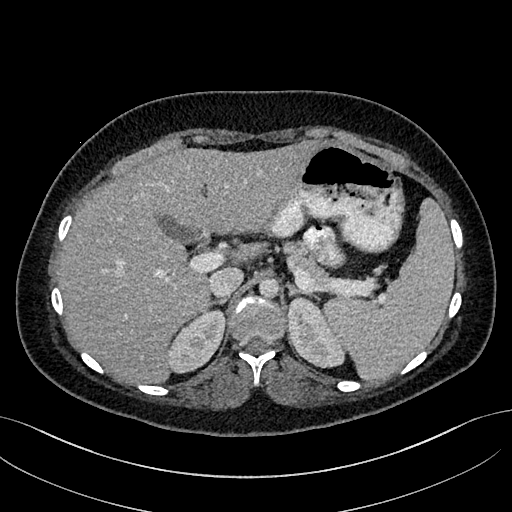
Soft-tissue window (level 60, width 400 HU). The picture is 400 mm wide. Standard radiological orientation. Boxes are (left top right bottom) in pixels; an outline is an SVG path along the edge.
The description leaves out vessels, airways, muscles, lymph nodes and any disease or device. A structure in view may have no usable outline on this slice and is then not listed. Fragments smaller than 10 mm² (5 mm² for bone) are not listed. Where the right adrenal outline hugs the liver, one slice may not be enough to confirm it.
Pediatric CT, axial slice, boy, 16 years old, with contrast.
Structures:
| Organ or tissue | Where |
|---|---|
| Vertebral canal | outline M254 337H259L264 341L265 347L263 351L260 353H253L248 348L249 341Z |
| Liver | outline M313 140L324 141L307 154L295 182L257 232L215 235L201 225L183 221L169 210L158 211L152 216L156 227L183 247L191 268L205 275L210 294L206 309L183 323L173 334L165 353V364L170 372L167 379L158 383L131 382L112 372L89 353L66 313L62 270L72 224L92 190L178 150L195 148L249 153Z; outline M251 242H267L269 244V248L265 253L238 265L232 263L229 260L228 253L232 248L241 244Z |
| Gallbladder | outline M161 212H168L186 224L199 226L205 232V236L202 239L190 243H180L175 241L162 231L154 220V216Z |
| Spleen | outline M426 198L433 199L441 209L453 246L454 271L447 306L434 336L408 362L384 377L363 379L353 358L326 319L324 303L335 298L374 301L386 291L415 251L420 206Z |
| Stomach | outline M324 144L343 146L381 165L399 181L404 196V216L399 235L389 249L373 254L358 251L342 240L332 219L316 220L309 216L286 238L263 233L298 181L309 155Z |
| Pancreas | outline M292 240L301 241L309 248L314 256L315 263L329 274L330 278L327 281H318L297 263L294 256L290 252H283L282 249L284 243Z |
| Small bowel | outline M312 224H324L329 226L333 230L337 243L347 256L345 263L341 267L337 269H332L322 265L317 261L313 251L303 240L304 233Z |
| Left adrenal | outline M289 284H292L302 291L316 295L320 298V300H317L312 296L301 293H294L289 295L290 289L286 286Z |
| Right kidney | outline M212 310L221 311L224 317V330L217 348L207 361L199 367L182 373L173 371L167 363V355L173 341L180 331L191 321Z |
| Left kidney | outline M298 297L311 301L317 307L337 338L344 353V359L340 364L331 367L318 366L306 360L295 349L288 328V311L290 302Z |
| Bone | outline M55 288L59 291L62 300L61 313H59L52 304L51 296Z; outline M68 216L71 218V223L65 236L62 239H60L58 234L60 223L64 218Z; outline M83 353H86L96 361L102 371L100 372L90 367L82 359Z; outline M140 385L159 386L167 391L161 395L150 394L142 391L139 388Z; (236 297 254 312); outline M269 351H273L275 354L273 357L266 360L262 364L259 371V378L255 383L254 372L252 367L247 361L239 355L240 353H246L257 358Z; (258 298 265 303); outline M341 381L355 382L359 385V387L351 391H343L338 387V384Z; outline M422 352H425V358L415 367L402 373L403 369L418 354Z; outline M456 293L459 294L461 302L457 311L452 316H450L449 306L453 296Z; outline M452 220H454L457 223L461 231L462 241L460 246L456 245L452 235L450 224Z |
| Body surface (skin) | outline M215 90H321L357 96L408 118L439 145L479 207L495 265V311L491 332L479 356L466 369L438 387L388 411L328 427L263 437H215L161 429L88 405L69 395L38 370L30 360L18 331L16 279L28 237L56 177L89 138L121 114L160 98Z |